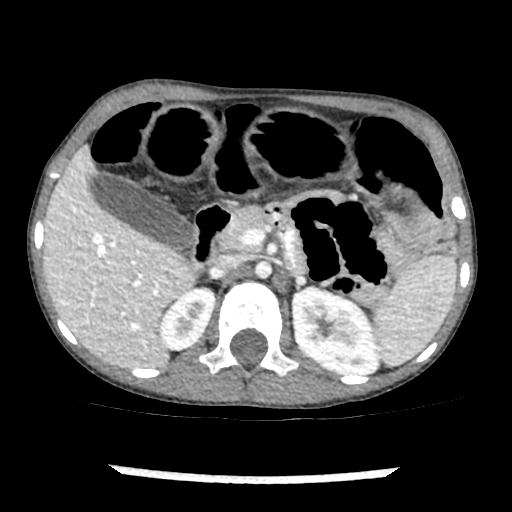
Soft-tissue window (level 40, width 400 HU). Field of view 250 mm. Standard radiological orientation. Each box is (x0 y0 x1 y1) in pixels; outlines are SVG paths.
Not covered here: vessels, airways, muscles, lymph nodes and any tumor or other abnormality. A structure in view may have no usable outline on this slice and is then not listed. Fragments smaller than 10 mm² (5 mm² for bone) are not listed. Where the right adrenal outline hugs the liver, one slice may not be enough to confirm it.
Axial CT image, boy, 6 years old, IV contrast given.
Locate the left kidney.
Outline M305 288L320 289L344 298L364 313L371 326L379 362L373 372L363 375L339 373L314 361L301 350L294 334L292 300L296 293Z.
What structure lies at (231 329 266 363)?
Spinal canal.
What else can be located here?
- Liver: outline M83 145L88 147L94 163L93 169L83 179L87 201L110 221L176 253L197 271L193 287L177 296L159 319L158 336L170 352L163 363L135 367L113 363L96 355L70 331L52 299L44 263L48 205L61 176Z
- Gallbladder: outline M91 172H103L127 179L166 202L192 226V243L182 249L167 247L105 215L86 195L85 179Z
- Large intestine: outline M143 100H160L164 104L153 114L145 128L138 161L129 165H102L98 163L90 150V141L96 128L118 110Z; outline M242 101L255 102L265 108L243 137L245 151L267 187L264 193L251 198L218 194L211 188L207 176L208 163L220 131V125L212 110L227 103Z; outline M364 114L387 115L401 120L429 149L443 178L446 209L455 224L457 257L448 253H427L410 261L392 278V265L400 252L401 239L383 214L389 211L406 213L408 207L401 198L376 202L358 190L353 182L355 160L345 123Z
- Stomach: outline M172 104L196 105L208 112L217 125L215 139L203 169L189 180H175L158 173L147 163L143 154L144 138L152 119L158 111Z; outline M276 108L308 111L336 124L344 133L350 149L349 172L339 179L315 183H291L271 175L250 153L246 136L264 113Z
- Right kidney: (160 288 214 350)
- Duodenum: outline M210 204L229 206L235 211V215L230 223L216 237L214 241V253L210 260L203 267H200L194 262L193 259L196 243L194 216L199 209Z
- Pancreas: outline M250 205H256L260 209L263 222L262 226L248 227L240 233L239 238L243 246L241 249L223 252L219 251L218 239L220 235L230 226L235 219L237 213L242 208Z
- Small intestine: outline M318 189L336 190L360 200L373 222L389 225L399 240V250L389 268L387 291L370 309L318 285L305 275H292L285 265L278 239L264 217V204Z
- Spleen: outline M429 255L448 256L456 263V285L450 306L427 344L407 361L390 366L378 354L373 327L374 311L401 272L414 261Z
- Bones: (34 222 44 247); (50 173 57 177); (58 320 76 343); (132 368 158 378); outline M243 283L265 286L277 300L281 318L279 349L286 358L297 363L295 368L289 369L282 375L260 365L268 350V341L265 335L254 327L240 329L232 336L229 350L236 363L220 367L212 373L209 366L200 361V356L212 352L218 346L220 310L225 296L234 286Z; (341 375 367 384); (417 343 436 361); (451 197 465 218); (460 262 469 286)
- Skin surface: outline M154 78L239 89L296 88L378 94L408 102L429 114L440 125L453 146L471 201L477 271L473 293L455 333L426 369L381 395L326 409L204 407L150 399L116 387L93 374L65 349L40 307L28 263V220L38 182L52 153L91 105L117 87Z